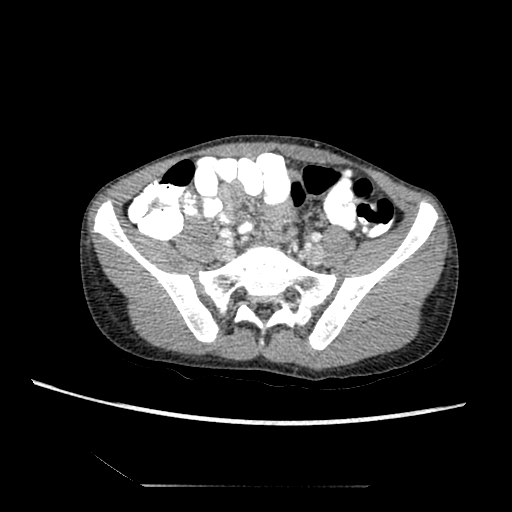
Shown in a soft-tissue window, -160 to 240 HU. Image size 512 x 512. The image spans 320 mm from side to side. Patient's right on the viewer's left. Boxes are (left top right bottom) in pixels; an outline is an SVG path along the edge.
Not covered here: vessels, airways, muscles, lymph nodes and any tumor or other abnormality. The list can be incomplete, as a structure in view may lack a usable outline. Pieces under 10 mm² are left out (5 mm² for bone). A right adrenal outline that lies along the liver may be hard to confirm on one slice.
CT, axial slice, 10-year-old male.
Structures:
Small intestine at outline M265 152L285 159L287 203L291 212L299 215L300 222L299 233L293 240L255 243L251 237L238 235L227 225L193 218L185 213L183 197L196 176L199 158L255 159Z; (323 168 355 229); about 35.4 cm² on this slice. Large intestine: outline M187 157L193 158L195 172L179 203L184 215L183 229L168 241L146 235L128 217L129 204L169 167Z; (287 164 342 208); (352 175 396 237); about 26.7 cm² on this slice. The skeleton is at outline M107 201L111 203L123 233L141 256L162 271L189 276L198 299L210 313L218 328L212 341L199 340L188 327L173 300L158 280L132 255L94 230L98 210Z; outline M255 247L276 248L313 272L335 276L331 291L320 303L309 309L310 316L304 323L295 322L292 326L285 322L266 325L273 314L282 308L280 300L287 304L292 313L298 311L302 294L296 286L304 292L317 286V279L313 276L296 278L272 296L252 295L240 285L229 294L223 311L206 293L199 280L200 271L216 270Z; outline M242 304H244L253 312L254 315L261 322L263 326L262 327L248 319H240L238 321L235 320L238 308Z; outline M421 202L431 205L437 214V219L424 242L373 285L358 302L336 336L323 349L312 347L309 337L345 278L371 273L382 265L405 239L415 221Z. The outer skin contour is at outline M243 134L295 136L329 144L426 190L438 200L455 236L458 281L445 333L425 357L409 366L378 375L305 381L261 371L202 369L142 359L120 349L103 334L88 308L80 269L82 220L93 197L112 180L144 164L203 142Z.